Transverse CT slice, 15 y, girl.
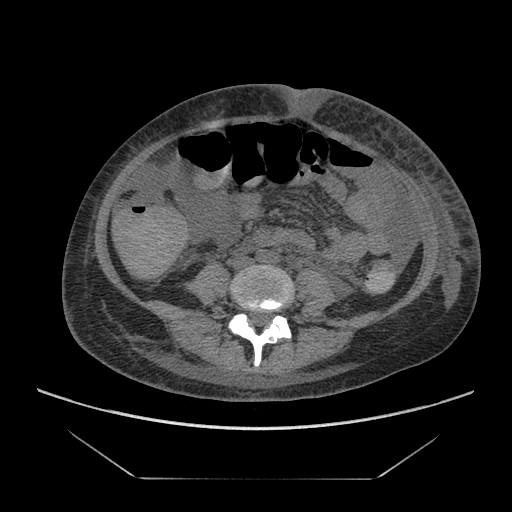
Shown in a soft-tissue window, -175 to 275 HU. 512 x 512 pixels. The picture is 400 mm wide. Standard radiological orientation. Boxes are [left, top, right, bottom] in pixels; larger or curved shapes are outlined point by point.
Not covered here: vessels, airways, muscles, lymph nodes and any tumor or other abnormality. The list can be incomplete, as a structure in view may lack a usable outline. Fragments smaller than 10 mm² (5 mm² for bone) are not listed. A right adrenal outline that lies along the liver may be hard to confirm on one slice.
Anatomy:
| Structure | Location |
|---|---|
| Large bowel | outline 254,120 291,120 300,127 301,146 295,176 280,185 262,183 255,187 237,187 222,181 210,190 196,189 174,153 174,142 191,132 221,129; [364, 260, 394, 294] |
| Small bowel | [235, 191, 262, 220]; [253, 225, 315, 249]; outline 308,129 371,155 391,174 395,202 385,228 388,247 384,255 373,255 367,251 354,261 341,262 322,254 322,249 332,243 326,235 328,228 334,227 343,233 366,231 317,183 309,182 293,189 288,186 300,171 300,153 |
| Bone | outline 239,314 243,314 245,316 248,325 257,335 260,335 271,324 275,317 281,316 285,319 287,323 290,335 288,337 280,337 274,342 266,342 261,347 260,360 259,363 256,365 254,363 255,353 253,344 247,338 233,332 230,328 230,322 235,316; [261, 300, 280, 309] |
| Body surface (skin) | outline 244,84 323,88 363,100 407,126 445,167 473,219 481,267 471,315 443,351 422,363 343,393 292,401 242,402 200,399 150,387 104,365 75,340 64,314 62,270 74,219 96,175 126,140 163,112 200,94 |